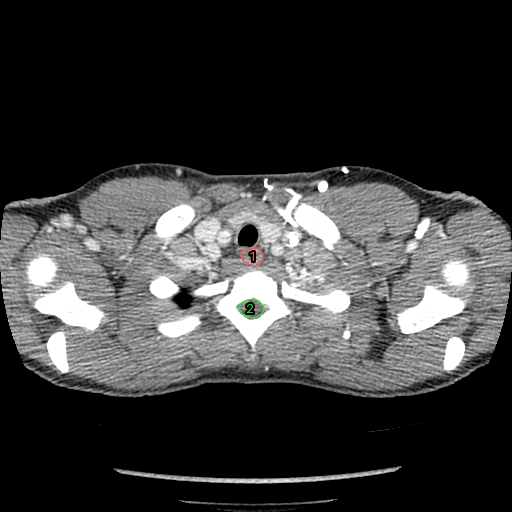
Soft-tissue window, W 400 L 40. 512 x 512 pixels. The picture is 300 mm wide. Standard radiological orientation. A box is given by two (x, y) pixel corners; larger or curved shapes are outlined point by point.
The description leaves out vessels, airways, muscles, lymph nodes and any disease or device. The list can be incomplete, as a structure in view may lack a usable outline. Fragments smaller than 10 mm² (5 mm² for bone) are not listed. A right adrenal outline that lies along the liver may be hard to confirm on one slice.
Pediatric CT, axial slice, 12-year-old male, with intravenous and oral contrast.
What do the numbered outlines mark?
1: esophagus
2: spinal canal
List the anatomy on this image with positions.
The spinal canal is at outline (248, 299) (257, 300) (263, 305) (263, 311) (257, 317) (247, 317) (242, 314) (239, 310) (240, 303). Right lung at (179, 296)-(186, 303). The esophagus is at outline (254, 247) (258, 248) (262, 253) (262, 260) (259, 264) (256, 265) (244, 262) (239, 254) (242, 250); 1.2 cm². Bones at outline (39, 258) (48, 258) (55, 267) (51, 278) (44, 284) (38, 284) (33, 282) (28, 272) (31, 264); outline (68, 283) (73, 285) (76, 295) (82, 301) (90, 306) (93, 306) (101, 313) (99, 322) (95, 328) (89, 329) (78, 325) (71, 325) (55, 315) (43, 313) (36, 307) (36, 302) (39, 298) (54, 293); outline (57, 332) (61, 333) (65, 339) (65, 353) (67, 358) (67, 369) (65, 371) (59, 369) (53, 363) (47, 348) (48, 340) (53, 334); outline (159, 278) (168, 278) (171, 280) (177, 287) (176, 291) (166, 297) (158, 297) (153, 294) (150, 289) (150, 286) (155, 280); outline (180, 205) (188, 206) (192, 210) (193, 217) (191, 221) (184, 228) (167, 239) (160, 236) (156, 230) (158, 220) (167, 211); outline (188, 316) (194, 316) (198, 321) (196, 326) (190, 331) (172, 337) (165, 334) (160, 329) (163, 324) (174, 322); outline (225, 280) (227, 281) (227, 288) (225, 291) (215, 293) (212, 295) (201, 295) (198, 292) (199, 289) (203, 286) (215, 284); outline (252, 271) (263, 273) (276, 284) (277, 295) (287, 311) (284, 316) (274, 320) (253, 343) (228, 318) (221, 314) (218, 308) (220, 300) (231, 291) (234, 281) (239, 276) with a hole (249, 298) (258, 299) (269, 307) (266, 312) (254, 320) (244, 317) (236, 309) (240, 302); outline (283, 283) (295, 283) (299, 289) (318, 295) (326, 295) (334, 290) (339, 290) (347, 296) (349, 299) (349, 303) (346, 308) (341, 311) (332, 311) (327, 307) (317, 303) (301, 301) (284, 296) (281, 291) (281, 286); outline (303, 205) (315, 208) (327, 216) (334, 223) (337, 228) (338, 236) (330, 248) (328, 248) (319, 237) (308, 232) (299, 224) (297, 211); outline (428, 286) (437, 288) (447, 296) (459, 299) (463, 303) (463, 307) (458, 313) (444, 317) (425, 329) (405, 333) (400, 327) (398, 316) (407, 309) (416, 306) (423, 299) (424, 291); outline (451, 338) (458, 338) (463, 343) (463, 355) (456, 366) (451, 369) (446, 369) (444, 367) (444, 356) (447, 344); outline (453, 262) (458, 262) (465, 269) (465, 279) (463, 282) (459, 284) (453, 284) (449, 282) (445, 274) (447, 266). The skin surface is at outline (139, 163) (176, 164) (213, 174) (277, 174) (336, 166) (364, 166) (395, 174) (432, 190) (462, 192) (477, 198) (510, 224) (510, 299) (490, 356) (479, 368) (446, 387) (418, 395) (385, 398) (359, 397) (289, 383) (213, 383) (159, 395) (117, 397) (69, 389) (45, 380) (24, 362) (1, 300) (1, 214) (18, 200) (67, 192) (103, 172).